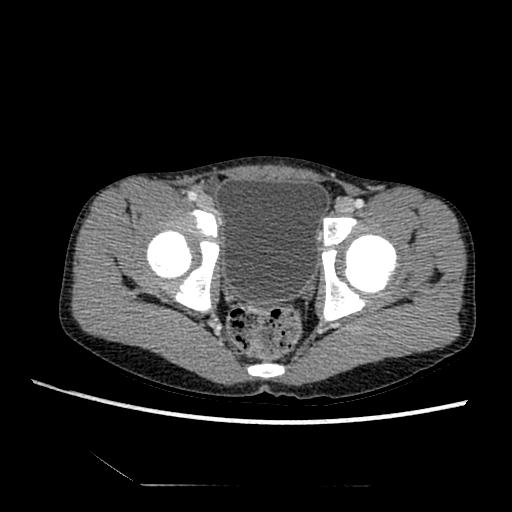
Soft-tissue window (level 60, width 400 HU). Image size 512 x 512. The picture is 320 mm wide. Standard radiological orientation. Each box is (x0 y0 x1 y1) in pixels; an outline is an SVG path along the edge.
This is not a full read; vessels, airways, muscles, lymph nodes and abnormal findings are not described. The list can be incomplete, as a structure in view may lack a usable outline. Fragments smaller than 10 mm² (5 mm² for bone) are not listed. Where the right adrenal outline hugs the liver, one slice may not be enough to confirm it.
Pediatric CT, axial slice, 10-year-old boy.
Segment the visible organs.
Head of the right femur at (148 232 190 277); area 6.1 cm². The bladder is at outline M231 177L310 181L327 192L329 205L317 234L318 266L298 296L276 303H252L229 287L223 271V223L216 202V188Z; area 45.9 cm². The rectum is at outline M285 303L293 304L302 318L299 341L289 353L276 360H264L248 357L231 344L225 324L228 311L233 306L237 304L272 306Z; area 14.4 cm². Head of the left femur: (346 235 397 290); area 9.1 cm². Remaining bones at outline M202 241L214 242L219 248L210 281V306L203 311L188 307L175 298L176 294L180 290L179 287L184 280L202 264V253L200 247V243Z; (192 210 217 237); (248 364 284 377); outline M330 249L336 251L334 261L336 276L354 293H356L361 300L364 301V305L360 310L333 320H327L323 314L325 303V276L322 253Z; (323 217 356 245). The body surface (skin) is at outline M250 156H284L317 162L365 178L414 186L451 203L469 228L475 255V326L466 346L428 369L370 393L341 399H292L269 395L217 397L173 389L128 373L74 342L62 327L58 307L70 234L85 204L104 187L133 174L173 172Z.